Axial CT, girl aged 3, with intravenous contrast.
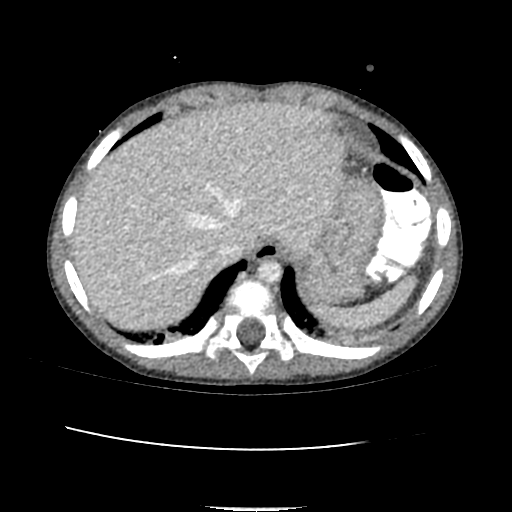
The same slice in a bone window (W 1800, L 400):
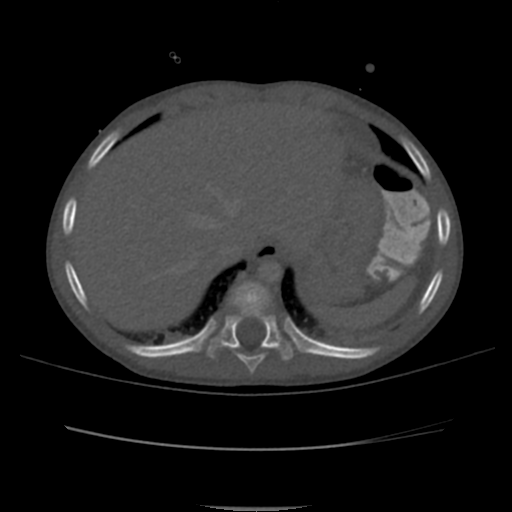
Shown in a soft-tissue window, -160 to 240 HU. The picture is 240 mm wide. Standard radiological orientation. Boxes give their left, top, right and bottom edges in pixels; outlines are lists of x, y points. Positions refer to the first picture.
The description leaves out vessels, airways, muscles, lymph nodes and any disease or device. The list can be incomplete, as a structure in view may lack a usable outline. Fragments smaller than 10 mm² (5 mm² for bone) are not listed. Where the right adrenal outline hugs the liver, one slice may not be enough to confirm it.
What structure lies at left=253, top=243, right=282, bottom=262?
Esophagus.
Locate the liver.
Outline (239, 102) (281, 103) (328, 113) (331, 130) (343, 144) (343, 156) (333, 206) (319, 237) (308, 254) (297, 258) (279, 241) (261, 235) (248, 252) (212, 275) (193, 308) (183, 318) (143, 330) (116, 325) (92, 303) (76, 263) (77, 215) (90, 180) (116, 149) (138, 134) (190, 112).
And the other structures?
- Right lung: left=139, top=116, right=158, bottom=128; outline (241, 262) (244, 263) (244, 266) (235, 272) (234, 277) (227, 284) (227, 288) (221, 296) (220, 300) (217, 302) (217, 308) (207, 317) (200, 327) (197, 328) (192, 325) (191, 318) (202, 303) (212, 281) (225, 270)
- Spinal canal: left=238, top=319, right=264, bottom=343
- Left lung: outline (288, 269) (291, 271) (293, 275) (293, 293) (303, 309) (304, 316) (299, 320) (296, 317) (296, 311) (294, 310) (293, 314) (291, 314) (286, 308) (284, 300) (282, 298) (282, 279); outline (374, 128) (384, 132) (405, 151) (405, 153) (409, 157) (415, 168) (414, 171) (399, 161) (394, 160) (382, 150) (380, 140) (374, 132)
- Stomach: outline (350, 176) (362, 177) (376, 191) (382, 209) (379, 234) (372, 252) (362, 264) (365, 282) (361, 294) (347, 303) (315, 302) (303, 292) (303, 274) (328, 223) (340, 185)
- Spleen: outline (410, 275) (415, 275) (417, 282) (409, 297) (390, 317) (370, 327) (359, 329) (337, 327) (319, 319) (309, 308) (311, 305) (349, 307) (364, 304) (379, 297) (403, 278)
- Large intestine: left=332, top=118, right=347, bottom=139; outline (375, 160) (396, 166) (416, 182) (429, 205) (431, 228) (420, 257) (401, 278) (392, 283) (371, 285) (365, 276) (365, 265) (374, 252) (384, 224) (382, 198) (370, 179) (370, 167)
- Skeleton: left=62, top=198, right=77, bottom=235; outline (67, 261) (72, 265) (75, 270) (85, 292) (87, 298) (87, 308) (80, 303) (70, 287) (64, 266); outline (115, 131) (119, 133) (117, 139) (104, 156) (92, 168) (89, 168) (88, 161) (95, 149) (109, 134); outline (211, 318) (215, 321) (215, 328) (204, 341) (201, 349) (198, 351) (192, 351) (164, 357) (144, 357) (133, 353) (126, 347) (127, 345) (157, 346) (194, 336) (207, 324); outline (245, 282) (256, 282) (266, 289) (269, 301) (262, 311) (266, 316) (273, 315) (275, 317) (281, 338) (291, 346) (292, 355) (290, 358) (283, 359) (278, 349) (261, 346) (266, 335) (266, 328) (264, 323) (254, 315) (244, 316) (236, 326) (235, 334) (239, 342) (237, 348) (217, 347) (212, 357) (208, 355) (207, 349) (210, 340) (220, 333) (226, 317) (240, 313) (240, 309) (231, 302) (231, 298) (234, 291); left=236, top=352, right=265, bottom=371; outline (287, 317) (301, 332) (315, 340) (338, 346) (378, 349) (373, 354) (358, 359) (329, 357) (300, 351) (292, 341) (289, 334) (284, 329) (284, 321); outline (402, 138) (405, 138) (412, 143) (422, 155) (429, 168) (430, 176) (428, 179) (422, 174) (406, 150) (402, 143); left=418, top=270, right=442, bottom=313; left=436, top=208, right=450, bottom=245
- Outer skin contour: outline (203, 81) (304, 81) (349, 92) (393, 118) (430, 157) (447, 184) (457, 211) (462, 244) (461, 269) (446, 310) (413, 346) (373, 371) (342, 381) (297, 386) (218, 387) (175, 383) (138, 374) (104, 353) (71, 321) (56, 297) (47, 265) (50, 221) (70, 172) (93, 140) (127, 109) (171, 88)